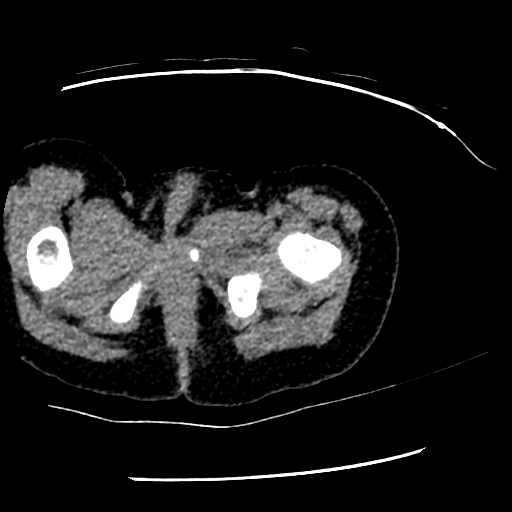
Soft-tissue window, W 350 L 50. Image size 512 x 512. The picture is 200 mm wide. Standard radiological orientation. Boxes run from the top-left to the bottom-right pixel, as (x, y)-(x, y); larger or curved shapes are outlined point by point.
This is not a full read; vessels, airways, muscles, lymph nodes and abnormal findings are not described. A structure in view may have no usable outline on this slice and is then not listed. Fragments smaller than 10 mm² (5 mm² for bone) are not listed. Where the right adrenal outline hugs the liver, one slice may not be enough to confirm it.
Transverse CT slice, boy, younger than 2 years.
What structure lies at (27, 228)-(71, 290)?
Upper right femur.
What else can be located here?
- Upper left femur: (279, 234)-(340, 280); area 3.1 cm²
- Remaining bones: outline (138, 283) (140, 284) (140, 287) (137, 293) (131, 317) (123, 322) (114, 321) (110, 316) (112, 307) (124, 293); (190, 249)-(198, 260); (228, 274)-(261, 317)
- Body surface (skin): outline (48, 138) (73, 138) (94, 146) (111, 160) (130, 189) (143, 178) (178, 168) (209, 168) (223, 172) (233, 177) (243, 190) (249, 190) (265, 174) (300, 164) (333, 164) (354, 172) (383, 199) (393, 219) (399, 244) (391, 301) (373, 342) (352, 366) (330, 379) (235, 407) (126, 399) (80, 389) (43, 373) (22, 354) (1, 308) (5, 304) (0, 240) (5, 205) (1, 201) (8, 192) (20, 160) (33, 144)